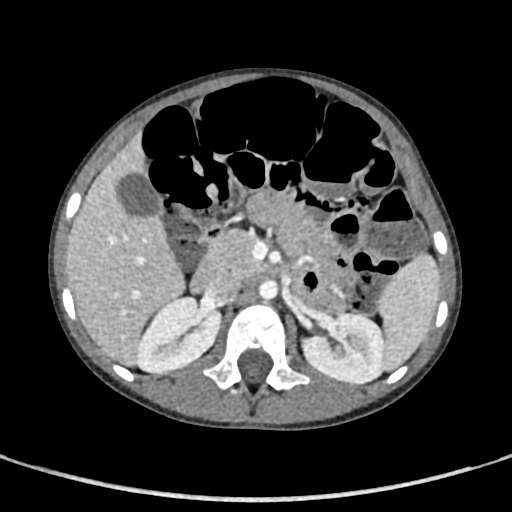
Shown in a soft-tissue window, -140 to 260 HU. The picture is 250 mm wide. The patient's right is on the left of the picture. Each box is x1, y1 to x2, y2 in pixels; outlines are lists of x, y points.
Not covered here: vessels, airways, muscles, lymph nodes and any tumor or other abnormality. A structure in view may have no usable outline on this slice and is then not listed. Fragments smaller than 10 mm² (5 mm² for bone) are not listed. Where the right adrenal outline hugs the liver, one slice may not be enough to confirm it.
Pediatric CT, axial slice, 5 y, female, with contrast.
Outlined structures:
- Vertebral canal: outline [252, 349, 262, 350, 266, 352, 270, 359, 270, 368, 268, 373, 263, 379, 257, 382, 248, 381, 242, 375, 238, 367, 238, 361, 242, 353]
- Liver: outline [138, 133, 142, 166, 127, 169, 117, 176, 112, 187, 113, 198, 130, 217, 159, 220, 183, 275, 184, 289, 145, 321, 135, 351, 135, 365, 129, 366, 106, 354, 86, 330, 70, 288, 67, 252, 74, 222, 92, 184]
- Gallbladder: outline [127, 171, 139, 171, 148, 179, 159, 201, 159, 210, 154, 217, 135, 217, 128, 214, 118, 203, 114, 194, 114, 186, 120, 175]
- Spleen: outline [421, 254, 431, 256, 438, 269, 439, 292, 433, 315, 413, 352, 397, 367, 386, 370, 383, 321, 378, 312, 378, 304, 397, 273]
- Pancreas: outline [233, 231, 245, 232, 256, 238, 251, 249, 251, 254, 261, 263, 261, 269, 246, 277, 221, 275, 206, 259, 206, 252, 209, 246, 224, 235]
- Duodenum: outline [203, 260, 211, 267, 216, 274, 216, 277, 202, 291, 195, 293, 190, 290, 190, 285, 196, 270]; x1=203 y1=224 x2=224 y2=242
- Small bowel: outline [276, 162, 299, 163, 301, 179, 308, 188, 338, 205, 354, 195, 377, 201, 390, 188, 403, 188, 427, 232, 427, 248, 405, 259, 375, 257, 367, 249, 358, 248, 349, 262, 344, 311, 328, 314, 309, 308, 294, 292, 291, 278, 281, 271, 290, 259, 277, 242, 273, 229, 254, 224, 246, 214, 247, 196, 266, 186, 268, 167]
- Large bowel: outline [266, 75, 299, 78, 335, 99, 367, 110, 380, 123, 380, 139, 395, 158, 395, 178, 386, 189, 373, 195, 357, 192, 328, 198, 307, 185, 298, 161, 270, 161, 265, 184, 248, 191, 237, 207, 218, 214, 203, 229, 201, 238, 207, 244, 205, 251, 197, 266, 185, 272, 170, 247, 160, 216, 160, 198, 146, 171, 142, 131, 164, 106, 180, 104, 194, 109, 200, 99, 212, 90]; outline [360, 249, 366, 251, 374, 259, 390, 258, 397, 260, 399, 263, 396, 272, 380, 294, 376, 303, 376, 312, 373, 315, 354, 312, 347, 306, 348, 289, 352, 275, 351, 261, 354, 254]
- Right kidney: outline [185, 297, 192, 297, 197, 308, 187, 333, 193, 331, 212, 312, 219, 312, 221, 320, 214, 340, 199, 356, 180, 368, 166, 372, 151, 372, 143, 369, 138, 365, 136, 355, 147, 328, 165, 305]
- Left kidney: outline [342, 313, 367, 318, 381, 331, 383, 364, 380, 373, 369, 381, 351, 383, 336, 379, 312, 367, 304, 357, 300, 343, 301, 337, 323, 336, 334, 352, 343, 353, 348, 348, 350, 341, 336, 328, 336, 318]
- Bone: x1=62 y1=289 x2=75 y2=318; x1=66 y1=193 x2=80 y2=217; x1=113 y1=365 x2=133 y2=381; outline [255, 305, 267, 306, 276, 313, 283, 328, 287, 365, 297, 374, 307, 377, 309, 379, 307, 383, 297, 383, 288, 389, 276, 389, 269, 384, 266, 379, 274, 361, 261, 345, 247, 347, 239, 354, 236, 364, 240, 379, 226, 388, 221, 388, 214, 379, 204, 373, 204, 370, 217, 365, 223, 359, 228, 332, 234, 319, 243, 310]; x1=387 y1=366 x2=406 y2=383; x1=434 y1=231 x2=446 y2=253; x1=436 y1=301 x2=447 y2=326
- Body surface (skin): outline [235, 70, 279, 76, 324, 76, 345, 83, 379, 102, 399, 120, 413, 140, 453, 226, 461, 260, 461, 301, 447, 345, 434, 365, 408, 392, 384, 408, 353, 421, 294, 431, 206, 427, 177, 421, 132, 401, 97, 377, 71, 346, 56, 315, 48, 281, 50, 232, 60, 198, 83, 157, 108, 128, 146, 100, 183, 82]